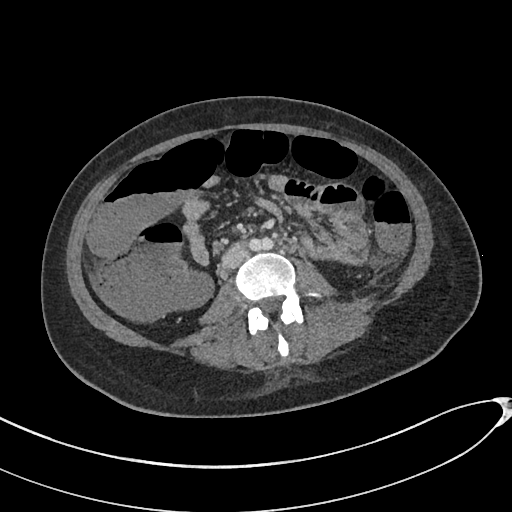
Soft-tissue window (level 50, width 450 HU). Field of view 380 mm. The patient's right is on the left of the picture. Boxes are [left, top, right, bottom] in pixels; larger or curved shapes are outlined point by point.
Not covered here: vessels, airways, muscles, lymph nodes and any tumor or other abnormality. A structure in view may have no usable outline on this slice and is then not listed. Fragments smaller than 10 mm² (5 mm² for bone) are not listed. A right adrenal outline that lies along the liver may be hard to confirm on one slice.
Pediatric CT, axial slice, girl, 15 years old, contrast given.
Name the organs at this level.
Large intestine and small intestine.
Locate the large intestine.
Outline 238,128 273,129 290,135 332,138 356,151 359,166 350,176 332,180 302,168 289,155 279,164 267,165 248,178 235,177 223,164 220,165 201,186 185,193 179,208 168,216 183,234 182,257 211,277 214,284 211,298 196,309 174,309 149,324 130,321 110,310 96,296 88,280 88,271 96,257 84,235 97,203 133,165 158,156 185,140 200,136 223,139 231,129; outline 371,174 381,177 393,189 400,190 408,202 412,218 411,240 408,247 399,255 392,255 383,251 376,239 371,209 359,188 360,181; 134.6 cm².
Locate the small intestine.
Outline 214,175 219,176 221,181 208,188 203,193 203,196 211,203 211,206 197,219 209,257 209,263 206,266 203,266 197,263 192,257 186,236 182,230 184,224 182,205 184,197 187,194 199,190; outline 255,196 266,198 279,207 283,213 283,219 281,223 274,214 254,202 253,199; outline 273,173 290,175 314,185 344,182 353,187 365,204 363,220 370,239 370,249 364,263 353,265 310,257 302,247 298,233 310,232 311,228 279,191 266,186 268,176; 42.5 cm².
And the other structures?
Bones: outline 258,254 282,256 292,266 295,276 293,288 298,297 302,315 300,323 294,320 287,324 280,317 282,303 286,298 284,294 274,293 253,300 246,297 239,290 236,284 236,276 239,269 249,259; outline 255,307 259,308 262,315 267,318 268,322 267,327 265,329 257,330 254,334 252,334 248,326 248,312; [278, 335, 288, 356]
Skin surface: outline 235,96 274,96 329,106 372,124 406,146 445,186 471,231 481,265 479,299 466,323 433,358 406,373 334,401 294,411 248,417 167,417 138,411 83,382 54,349 44,323 41,295 42,260 48,232 58,205 74,178 119,136 167,110